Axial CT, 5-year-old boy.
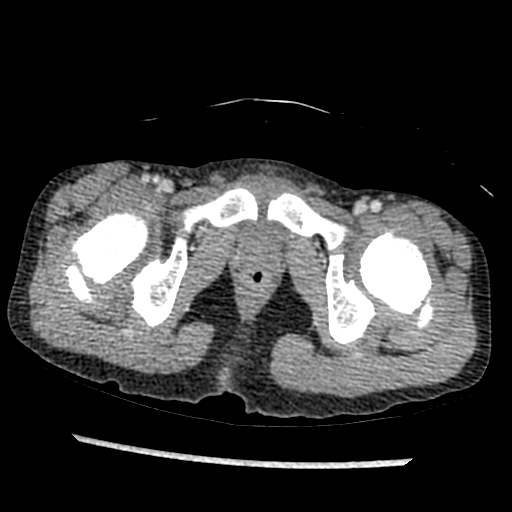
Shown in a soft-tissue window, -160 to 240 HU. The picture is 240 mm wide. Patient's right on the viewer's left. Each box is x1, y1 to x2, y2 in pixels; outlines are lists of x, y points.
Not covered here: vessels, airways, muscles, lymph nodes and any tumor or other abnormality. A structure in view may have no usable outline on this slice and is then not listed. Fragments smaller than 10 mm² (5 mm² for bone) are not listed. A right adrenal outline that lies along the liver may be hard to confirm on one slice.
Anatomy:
Bladder at x1=239 y1=219 x2=282 y2=259; area 3.3 cm². Rectum at x1=232 y1=264 x2=274 y2=306; area 3.3 cm². Upper right femur: outline [69, 267, 74, 268, 79, 273, 91, 298, 89, 301, 85, 302, 79, 300, 72, 291, 67, 276, 67, 270]; outline [116, 213, 130, 213, 143, 220, 147, 227, 147, 239, 141, 249, 120, 271, 105, 281, 98, 282, 85, 275, 77, 253, 77, 241, 105, 218]; area 8.4 cm². Upper left femur at outline [390, 234, 406, 238, 414, 244, 429, 275, 428, 292, 415, 308, 409, 311, 401, 312, 379, 297, 368, 285, 364, 273, 364, 257, 368, 248, 376, 240]; x1=422 y1=304 x2=432 y2=325; area 8.7 cm². Remaining bones at outline [178, 238, 185, 241, 186, 269, 168, 316, 160, 323, 150, 326, 132, 306, 134, 290, 131, 283, 150, 262, 157, 259, 162, 264, 164, 263, 171, 255]; outline [238, 188, 247, 190, 254, 197, 257, 206, 257, 217, 255, 219, 245, 218, 227, 226, 216, 226, 206, 217, 202, 217, 195, 221, 190, 226, 189, 230, 185, 229, 185, 212, 198, 206, 203, 206, 222, 196, 226, 192]; outline [285, 193, 298, 197, 319, 216, 333, 224, 343, 227, 345, 230, 341, 241, 334, 248, 329, 249, 326, 239, 319, 232, 315, 232, 310, 236, 304, 236, 292, 231, 279, 220, 269, 219, 268, 207, 270, 202]; outline [338, 254, 343, 255, 342, 275, 344, 281, 348, 283, 352, 280, 354, 285, 372, 303, 375, 312, 362, 335, 347, 343, 336, 341, 329, 332, 325, 279, 330, 265, 330, 256]; x1=417 y1=316 x2=423 y2=327. Body surface (skin) at outline [234, 158, 284, 161, 346, 186, 418, 196, 441, 207, 465, 225, 483, 250, 490, 283, 490, 350, 477, 379, 457, 392, 370, 415, 325, 419, 271, 418, 250, 411, 228, 396, 173, 402, 133, 395, 60, 369, 37, 356, 18, 339, 9, 320, 8, 299, 30, 212, 44, 187, 55, 176, 74, 166, 112, 160, 198, 165].